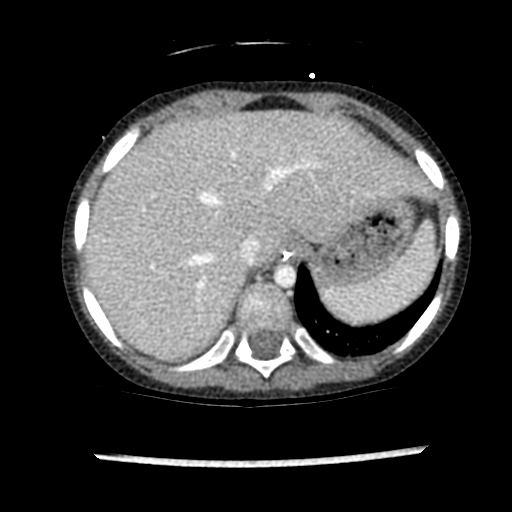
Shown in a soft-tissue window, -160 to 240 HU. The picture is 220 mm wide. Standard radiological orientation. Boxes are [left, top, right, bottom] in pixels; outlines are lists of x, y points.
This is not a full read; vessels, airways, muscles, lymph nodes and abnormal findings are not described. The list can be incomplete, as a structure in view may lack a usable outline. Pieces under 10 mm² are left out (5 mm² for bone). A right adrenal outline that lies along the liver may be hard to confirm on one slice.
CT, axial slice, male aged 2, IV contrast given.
Anatomy:
Liver: outline 255,111 332,113 354,120 415,167 429,182 434,198 429,202 419,195 402,195 359,215 325,243 283,243 272,257 246,271 227,321 203,350 181,362 168,361 142,351 117,330 102,306 88,272 86,249 96,198 117,164 159,123 195,113. Spinal canal: [251, 330, 280, 356]. Esophagus at [278, 244, 301, 264]. Left lung: outline 303,268 307,272 315,292 317,302 324,312 338,325 333,332 333,336 337,339 337,343 335,344 328,346 320,341 312,334 300,318 296,307 296,286 298,283 298,275; outline 430,289 431,294 427,304 411,325 397,337 394,337 389,334 392,330 387,325 388,323 414,306. Spleen: outline 428,218 434,223 437,258 429,281 416,297 390,315 357,324 340,318 322,302 317,291 320,284 356,282 372,276 404,248 420,224. Stomach: outline 392,201 408,201 413,208 413,226 402,248 381,268 366,277 329,282 319,266 320,252 355,220. Skeleton at [74, 200, 89, 248]; outline 84,289 86,289 93,295 109,322 113,334 120,345 118,346 113,343 101,330 92,317 84,299; outline 134,131 136,131 137,135 131,147 111,168 104,171 104,163 112,148 128,133; outline 226,331 229,331 232,334 233,341 225,356 220,361 208,367 200,369 179,369 207,353 220,340 224,332; outline 244,337 251,350 250,356 255,360 267,361 278,358 281,355 280,349 285,339 287,339 293,348 294,352 290,355 289,359 278,364 269,372 267,376 265,376 258,369 249,363 242,361 236,354 236,350; [295, 329, 332, 363]; outline 438,297 439,305 430,322 410,344 398,351 397,349 405,341 417,321 433,300; [416, 150, 443, 188]; [445, 217, 458, 258]. Outer skin contour: outline 218,80 327,80 367,89 390,100 414,118 451,166 463,191 470,219 471,245 465,284 443,332 420,358 398,375 368,387 316,397 259,401 200,399 161,393 128,381 101,358 84,335 70,306 61,268 64,217 82,169 114,124 139,103 168,90.